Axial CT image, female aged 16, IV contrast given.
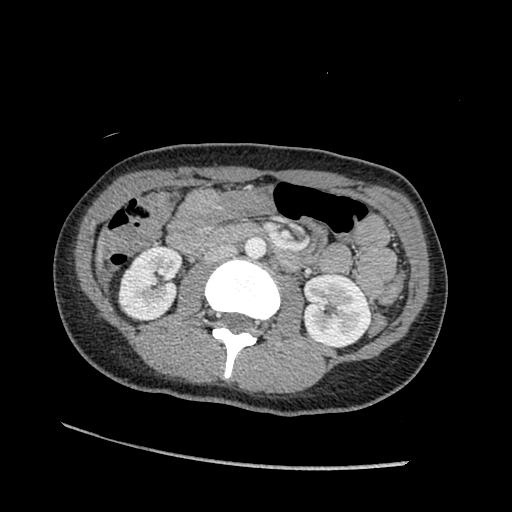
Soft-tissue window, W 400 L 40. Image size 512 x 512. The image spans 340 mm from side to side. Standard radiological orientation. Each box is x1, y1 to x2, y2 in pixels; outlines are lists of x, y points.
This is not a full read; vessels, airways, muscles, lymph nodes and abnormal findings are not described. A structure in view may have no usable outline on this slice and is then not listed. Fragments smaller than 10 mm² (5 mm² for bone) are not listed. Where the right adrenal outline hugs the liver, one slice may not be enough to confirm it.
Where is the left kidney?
Outline [326, 274, 341, 275, 352, 281, 364, 296, 370, 314, 369, 324, 364, 332, 352, 343, 340, 347, 326, 345, 313, 339, 304, 322, 305, 309, 311, 303, 304, 294, 304, 286, 311, 278].
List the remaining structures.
Spinal canal: x1=223 y1=312 x2=250 y2=333
Liver: x1=95 y1=231 x2=102 y2=272
Duodenum: outline [248, 222, 256, 223, 262, 227, 270, 240, 277, 247, 295, 251, 301, 258, 301, 263, 298, 269, 292, 272, 284, 269, 278, 262, 270, 244, 265, 238, 258, 234, 253, 234, 233, 242, 213, 245, 206, 249, 197, 258, 193, 260, 190, 259, 203, 245, 211, 232, 217, 228, 231, 224]
Small intestine: outline [278, 180, 354, 198, 365, 203, 382, 219, 390, 233, 387, 245, 396, 253, 397, 266, 376, 299, 368, 298, 348, 275, 322, 273, 316, 265, 308, 264, 301, 253, 310, 243, 309, 231, 301, 223, 277, 214, 219, 223, 189, 255, 165, 243, 164, 228, 190, 190, 204, 187, 216, 191, 246, 189]
Large intestine: outline [166, 191, 176, 191, 181, 195, 156, 239, 135, 252, 117, 271, 110, 272, 105, 264, 104, 236, 106, 224, 112, 213, 135, 195, 143, 196, 150, 192]; x1=367 y1=313 x2=388 y2=337; outline [400, 271, 404, 272, 405, 274, 404, 284, 400, 293, 391, 305, 381, 305, 378, 301, 379, 297, 395, 275]
Right kidney: outline [158, 246, 174, 250, 182, 261, 171, 279, 163, 281, 162, 277, 154, 271, 153, 274, 157, 282, 150, 288, 154, 290, 165, 284, 173, 283, 176, 288, 175, 296, 167, 309, 159, 316, 150, 319, 137, 319, 126, 314, 120, 304, 118, 298, 121, 279, 143, 251]
Skeleton: outline [234, 259, 248, 262, 266, 271, 276, 285, 280, 303, 275, 312, 266, 319, 255, 318, 236, 311, 216, 310, 206, 298, 205, 286, 209, 277, 222, 264]; outline [221, 327, 226, 328, 233, 334, 240, 334, 246, 332, 256, 339, 255, 343, 244, 346, 237, 353, 234, 358, 231, 373, 227, 378, 224, 376, 227, 358, 227, 350, 225, 344, 222, 340, 215, 338, 212, 334, 212, 331, 214, 329]
Outer skin contour: outline [206, 142, 250, 142, 326, 150, 390, 168, 413, 186, 427, 210, 441, 246, 447, 273, 447, 300, 439, 333, 427, 359, 403, 387, 361, 409, 289, 417, 132, 389, 101, 373, 79, 353, 58, 311, 52, 271, 58, 236, 69, 213, 88, 189, 120, 161, 163, 146]